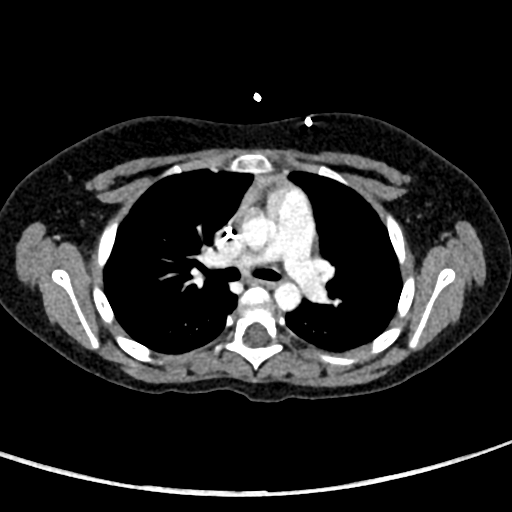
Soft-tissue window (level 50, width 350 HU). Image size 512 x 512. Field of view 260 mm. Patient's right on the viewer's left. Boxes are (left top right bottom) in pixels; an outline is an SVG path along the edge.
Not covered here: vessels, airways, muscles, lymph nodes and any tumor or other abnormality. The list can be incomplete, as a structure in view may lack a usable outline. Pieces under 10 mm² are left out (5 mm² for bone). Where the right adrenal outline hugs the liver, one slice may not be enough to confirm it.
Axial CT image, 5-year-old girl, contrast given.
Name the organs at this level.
Right lung, thymus, spinal canal, esophagus and left lung.
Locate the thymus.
Outline M279 173H282L284 175L282 179H279L265 186L261 191L260 197L255 202L245 207L241 206L247 192L259 175H274Z.
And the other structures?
- Right lung: outline M195 170L251 176L233 214L213 233L211 242H202L198 252L192 256L210 271L236 269L239 276L229 281L227 286L237 299L215 337L187 351L166 353L136 340L120 324L106 295L104 270L118 229L140 197L168 176Z with a hole M194 266L206 276L200 289L194 284H184Z
- Spinal canal: (244 323 268 347)
- Esophagus: (246 278 275 288)
- Left lung: outline M297 172L335 180L361 196L383 224L397 259L401 290L392 317L377 336L349 349L335 351L319 347L296 334L286 322L287 314L304 300L334 306L340 301L328 295L327 284L335 276L337 268L320 251L312 204L308 195L292 180V175Z
- Bones: outline M58 269L63 270L68 275L77 305L97 342L96 347L92 345L90 338L78 316L69 294L61 285L56 283L52 279V272Z; (94 289 112 322); outline M114 224L116 225V227L113 243L107 258L101 265L98 261V251L100 242L104 233Z; outline M119 337L132 340L144 346L148 350L147 356L149 360H140L130 355L118 343L117 339Z; outline M255 308H260L269 312L274 320L276 331L275 335L273 337L270 335L266 327L259 321H253L246 326L241 336L242 344L252 349L266 348L273 345L281 346V349L278 352L262 360L255 368L253 364L244 356L226 347L235 339L236 326L238 321L245 316V313L248 310H253Z; (230 155 269 175); (241 287 268 304); (319 167 343 181); (322 356 352 364); (373 328 399 352); outline M389 218L395 222L401 232L404 246L403 261H400L390 238L388 230Z; (398 278 414 315); outline M446 268H449L454 272V278L440 290L434 299L424 326L419 334L416 344L413 347L410 345V343L434 292L438 276L440 272Z
- Skin surface: outline M321 112H348L374 117L417 138L477 184L510 234V291L469 338L431 367L387 389L340 398L263 402L226 391L148 393L112 383L80 368L1 310V201L25 176L55 154L108 126L142 116L176 115L254 123Z